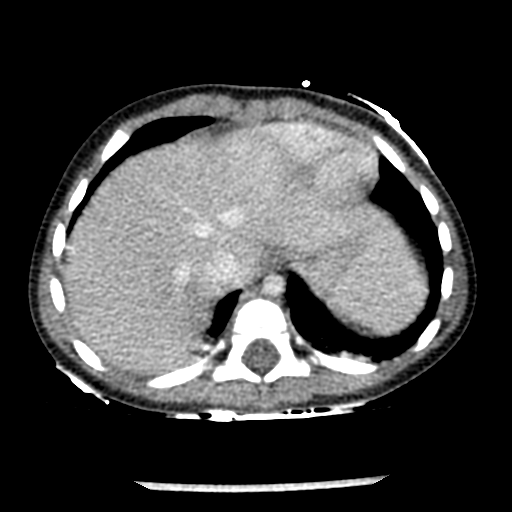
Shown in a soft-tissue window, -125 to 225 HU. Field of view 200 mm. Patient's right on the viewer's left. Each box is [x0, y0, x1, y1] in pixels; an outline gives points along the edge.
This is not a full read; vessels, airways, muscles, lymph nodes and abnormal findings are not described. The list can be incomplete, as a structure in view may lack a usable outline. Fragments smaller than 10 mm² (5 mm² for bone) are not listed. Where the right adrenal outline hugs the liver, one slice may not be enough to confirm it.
CT, axial slice, male under 2 years old, with intravenous and oral contrast.
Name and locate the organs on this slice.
The liver is at outline 239,128 256,128 268,133 301,181 317,197 336,205 368,203 391,222 324,251 292,254 279,249 268,250 259,261 260,275 253,279 245,276 233,252 227,249 215,252 201,273 201,290 209,311 186,362 156,375 138,375 111,364 81,337 64,295 64,260 80,217 108,175 135,154. Right lung at outline 184,117 203,117 207,118 209,122 195,127 173,139 156,143 129,154 110,169 94,185 107,162 138,130 156,120; [213, 294, 235, 330]. The spinal canal is at [243, 338, 279, 375]. The esophagus is at [261, 252, 283, 273]. The heart is at outline 272,121 314,123 363,138 377,157 375,180 370,190 362,199 349,202 332,202 315,193 278,140 265,128 264,125. Left lung: outline 292,280 297,280 301,285 302,291 320,305 328,319 340,330 349,334 352,338 336,338 323,335 314,341 305,337 296,328 292,321 291,308 287,297 288,287; outline 382,159 389,162 421,198 437,233 441,253 441,279 433,311 421,330 407,342 400,341 400,339 427,309 431,294 431,277 424,250 413,228 374,198 374,192 381,179 380,161. The stomach is at outline 361,238 365,241 363,249 354,257 331,290 325,295 320,293 299,266 298,263 300,260 307,256 341,248. Spleen at outline 386,226 396,228 412,249 425,276 427,297 408,325 381,335 344,319 329,307 327,300 366,247 368,235. Bones at [50, 278, 64, 311]; [52, 224, 65, 256]; [68, 179, 87, 211]; [74, 340, 103, 370]; [102, 130, 128, 160]; outline 205,358 207,359 203,364 205,367 197,375 183,383 163,388 149,385 149,382 157,377 180,368 190,366 196,363 198,359 202,360; outline 255,299 267,300 280,309 286,323 281,333 285,332 289,336 288,342 294,357 309,366 307,375 282,375 272,381 265,381 264,377 277,365 281,355 269,339 257,337 245,347 240,360 260,378 258,382 242,377 220,381 214,379 213,374 216,368 225,364 232,349 232,337 237,333 234,325 238,312 245,304; outline 315,351 327,356 338,358 345,355 347,358 360,361 366,364 370,364 375,368 372,371 365,374 349,374 338,371 322,364 316,355; outline 375,136 383,140 395,152 404,165 405,169 403,171 397,168 381,151 374,140; [415, 319, 439, 350]; [420, 185, 438, 214]; [438, 222, 451, 251]; [441, 268, 452, 298]. Skin surface: outline 194,84 302,86 374,110 403,137 435,173 453,201 465,227 475,263 477,289 471,318 458,341 443,357 410,381 349,411 336,407 251,413 214,409 201,414 173,416 102,399 77,377 57,366 36,331 28,302 32,253 56,187 80,146 110,115 156,92.